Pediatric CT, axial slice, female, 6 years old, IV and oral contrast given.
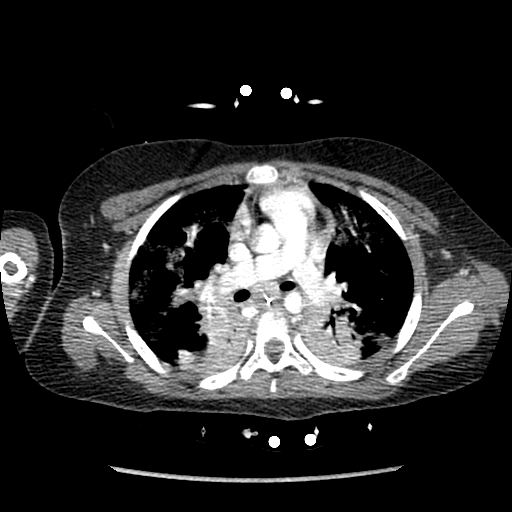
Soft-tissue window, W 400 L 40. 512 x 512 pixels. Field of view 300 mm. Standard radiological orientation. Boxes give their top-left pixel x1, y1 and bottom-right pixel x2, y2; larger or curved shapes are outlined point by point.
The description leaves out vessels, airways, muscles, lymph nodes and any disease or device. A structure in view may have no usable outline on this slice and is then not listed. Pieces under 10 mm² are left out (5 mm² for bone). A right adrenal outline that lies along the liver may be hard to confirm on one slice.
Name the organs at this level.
Right lung, heart, esophagus, spinal canal and left lung.
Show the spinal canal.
At x1=265 y1=339 x2=283 y2=356.
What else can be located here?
Right lung: outline [221, 185, 243, 186, 244, 193, 227, 226, 227, 256, 222, 263, 216, 263, 205, 278, 188, 287, 178, 286, 172, 296, 175, 304, 191, 302, 195, 305, 200, 315, 198, 331, 204, 338, 204, 344, 198, 349, 180, 349, 171, 361, 164, 361, 139, 334, 130, 313, 134, 295, 129, 282, 132, 261, 152, 227, 175, 203, 191, 193] with a hole [192, 225, 198, 228, 198, 232, 189, 246, 186, 231]
Heart: outline [280, 180, 303, 182, 331, 213, 334, 231, 323, 258, 312, 268, 288, 278, 263, 279, 242, 271, 233, 263, 228, 253, 228, 239, 234, 216, 245, 195, 260, 185]
Esophagus: x1=260 y1=293 x2=277 y2=306
Left lung: outline [315, 182, 335, 186, 367, 203, 397, 234, 411, 263, 413, 294, 403, 323, 396, 334, 384, 337, 378, 350, 369, 356, 363, 355, 362, 337, 348, 316, 349, 304, 343, 295, 347, 285, 338, 281, 334, 273, 325, 270, 328, 247, 339, 240, 342, 228, 332, 211, 312, 191, 310, 185]
Bones: x1=0 y1=252 x2=27 y2=283; outline [87, 316, 90, 316, 101, 329, 123, 351, 132, 358, 132, 360, 128, 361, 107, 337, 99, 333, 94, 333, 86, 330, 83, 325, 83, 320]; outline [127, 328, 132, 330, 141, 338, 155, 356, 159, 366, 165, 371, 159, 372, 151, 367, 145, 361, 131, 343, 128, 336]; outline [175, 196, 178, 196, 178, 198, 157, 218, 147, 232, 144, 240, 138, 246, 133, 255, 128, 259, 130, 256, 129, 253, 132, 249, 133, 242, 142, 226, 164, 202]; outline [231, 366, 237, 366, 235, 377, 225, 385, 214, 389, 208, 389, 201, 385, 203, 380, 207, 377, 223, 372]; outline [267, 312, 281, 314, 291, 346, 303, 359, 307, 358, 294, 343, 294, 338, 298, 334, 304, 345, 321, 361, 359, 372, 359, 376, 355, 379, 336, 381, 319, 375, 313, 365, 310, 367, 310, 371, 302, 373, 293, 364, 289, 364, 279, 368, 276, 367, 271, 371, 258, 367, 247, 379, 244, 379, 240, 371, 255, 351, 260, 318] with a hole [272, 337, 280, 339, 284, 343, 284, 351, 276, 365, 270, 362, 263, 349, 264, 343]; x1=246 y1=167 x2=278 y2=183; outline [362, 192, 375, 198, 395, 216, 401, 229, 405, 234, 405, 237, 401, 236, 363, 198, 361, 194]; outline [466, 300, 473, 305, 472, 310, 469, 313, 460, 315, 450, 321, 437, 334, 429, 344, 429, 346, 411, 362, 403, 378, 394, 383, 390, 382, 387, 378, 393, 372, 415, 356, 430, 340, 455, 307]; outline [417, 295, 419, 296, 421, 303, 421, 311, 417, 324, 405, 344, 400, 349, 397, 350, 396, 348, 398, 346, 400, 332, 408, 315, 410, 307]
Skin surface: outline [329, 137, 368, 138, 411, 153, 438, 173, 479, 217, 510, 242, 510, 299, 489, 359, 473, 382, 449, 393, 394, 407, 330, 413, 310, 420, 278, 420, 229, 413, 129, 411, 63, 397, 33, 378, 12, 334, 1, 300, 0, 234, 3, 216, 13, 211, 26, 211, 44, 220, 54, 252, 52, 284, 55, 287, 63, 274, 60, 203, 73, 180, 104, 153, 123, 146, 171, 139, 277, 144]